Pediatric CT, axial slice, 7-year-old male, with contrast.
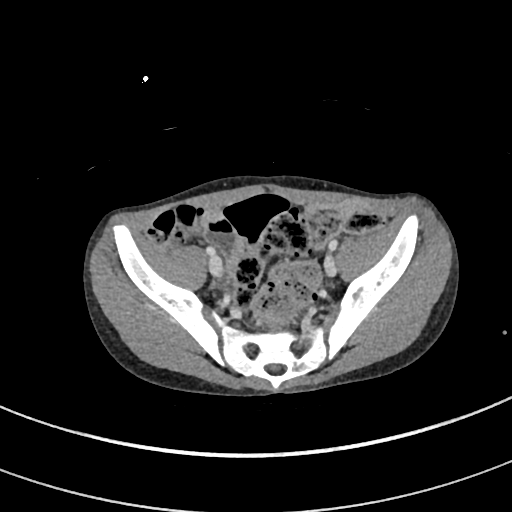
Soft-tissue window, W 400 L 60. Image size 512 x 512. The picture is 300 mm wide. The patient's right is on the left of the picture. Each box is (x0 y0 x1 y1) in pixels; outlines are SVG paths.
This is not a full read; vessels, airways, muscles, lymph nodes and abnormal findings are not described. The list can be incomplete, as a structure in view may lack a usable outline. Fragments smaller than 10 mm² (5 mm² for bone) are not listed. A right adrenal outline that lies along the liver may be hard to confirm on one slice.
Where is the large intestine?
Outline M262 192L285 197L302 211L311 226L323 213L367 210L386 216L383 226L362 234L342 231L323 249L310 254L322 273L317 286L318 299L290 323L280 327L264 324L251 310H242L232 301V272L242 240L221 208Z.
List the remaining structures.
Small intestine: outline M184 203L218 209L240 240V247L233 258L229 282L221 289L217 287L216 281L223 272L226 261L218 248L207 242L202 236L190 235L182 245L166 252L156 250L146 237L144 230L156 215Z; outline M352 198L363 200L368 203L372 207V209H351L344 212H340L334 209H320L312 222L307 218L305 214V207L308 204L320 202L336 203Z
Bones: outline M117 225H124L129 230L142 257L160 277L171 284L189 290L197 297L202 305L200 310L202 317L217 336V348L223 365L133 282L118 252L113 229Z; outline M214 313L225 326L244 335L278 333L291 335L294 339L290 342L288 350L298 360L312 347L314 332L321 329L325 356L313 369L286 379L274 387L269 380L253 374L245 375L227 362L224 356L222 327L214 317Z with a hole M248 341L256 343L261 350L253 361L246 357L241 348Z with a hole M269 362L284 363L288 368L287 371L281 376H271L263 369V366Z; outline M410 216H415L417 219L416 240L413 253L403 273L330 358L328 341L330 330L340 313L341 301L348 286L385 255L403 223Z
Skin surface: outline M241 175L305 176L368 192L414 193L429 200L451 231L459 266L457 294L451 315L431 347L409 365L378 378L267 397L205 395L168 389L137 377L117 362L94 328L84 294V257L94 229L115 209L156 202L211 180Z